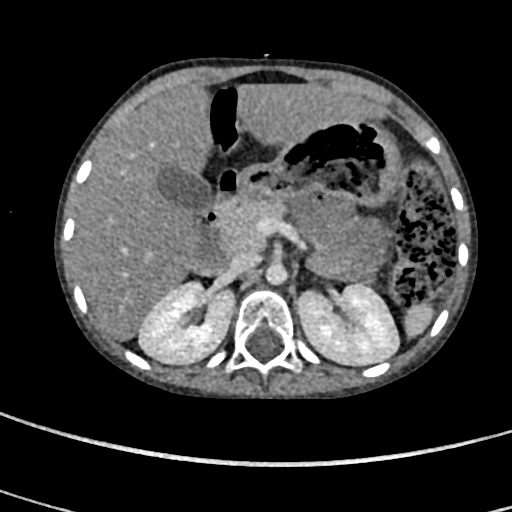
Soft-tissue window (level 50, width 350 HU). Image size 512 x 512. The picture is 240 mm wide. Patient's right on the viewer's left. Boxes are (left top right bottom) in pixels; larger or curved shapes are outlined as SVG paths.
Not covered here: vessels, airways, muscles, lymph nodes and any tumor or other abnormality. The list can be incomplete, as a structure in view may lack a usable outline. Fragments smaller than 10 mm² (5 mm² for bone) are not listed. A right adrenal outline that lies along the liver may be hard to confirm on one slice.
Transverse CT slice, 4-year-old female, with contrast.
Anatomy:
The liver is at outline M185 85L197 86L205 94L207 154L199 170L174 160L160 163L152 170L149 185L159 200L194 217L197 227L191 259L183 279L156 300L133 336L121 340L97 320L75 266L73 238L78 209L96 159L120 125L148 99Z; outline M243 83L314 84L370 102L384 114L373 119H325L286 143H270L256 135L238 114V87Z. The right kidney is at outline M191 281L201 283L202 294L198 302L179 317V324L183 327L190 324L199 326L205 319L213 296L218 291L229 288L235 296L229 325L215 349L200 361L191 364L162 363L139 346L138 328L153 306L168 291Z. The gallbladder is at (152 163 211 214). Duodenum: outline M229 166L236 170V185L239 191V198L220 221L215 232L219 247L231 254L229 266L218 275H199L193 270L192 262L198 238L200 218L208 210L216 195L219 173Z. Large intestine: (208 83 241 154); outline M421 157L428 158L439 172L452 209L456 240L455 273L445 289L432 300L416 301L401 311L388 295L398 191L409 164Z. Pancreas: (218 199 288 252). Stomach at outline M328 120L371 121L393 135L402 169L395 190L383 205L366 206L318 189L286 198L251 196L240 189L238 178L246 167L274 161L298 136Z. The spinal canal is at (247 328 281 358). Small intestine: outline M314 191L355 205L362 216L378 218L393 231L390 257L376 272L374 286L331 279L305 267L306 257L314 246L291 217L289 200Z. Left kidney at outline M351 284H361L378 294L393 319L399 335V346L384 361L363 366L336 363L321 355L304 334L298 312L300 296L309 289L321 294L331 302V308L340 317L351 322V314L343 298L345 288Z. Spleen at (404 302 433 339). The bones are at (64 219 74 239); (74 287 86 311); (76 161 91 182); (126 352 149 369); (208 352 224 367); outline M264 291L277 295L285 303L292 323L290 338L294 346L293 353L300 362V367L296 371L283 365H274L265 372L248 365L231 370L228 367V363L235 352L236 325L240 317L242 302L251 294Z with a hole M268 325L282 335L285 347L278 356L262 365L247 352L244 342L247 335L256 327L262 329Z; (298 342 318 363); (364 363 388 376); (426 138 439 153); (431 311 447 335); (451 188 462 209); (458 244 467 265). Skin surface: outline M206 57L292 58L362 68L399 87L440 129L459 162L471 193L477 224V265L471 292L459 321L438 351L417 369L376 389L336 399H207L170 393L133 377L106 359L82 333L64 297L54 256L56 212L69 167L96 123L133 83L164 64Z.